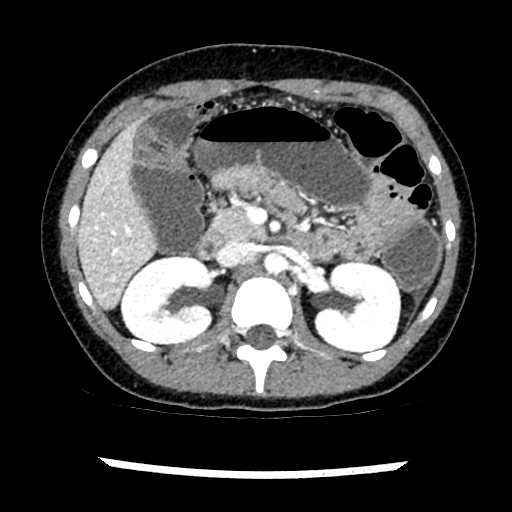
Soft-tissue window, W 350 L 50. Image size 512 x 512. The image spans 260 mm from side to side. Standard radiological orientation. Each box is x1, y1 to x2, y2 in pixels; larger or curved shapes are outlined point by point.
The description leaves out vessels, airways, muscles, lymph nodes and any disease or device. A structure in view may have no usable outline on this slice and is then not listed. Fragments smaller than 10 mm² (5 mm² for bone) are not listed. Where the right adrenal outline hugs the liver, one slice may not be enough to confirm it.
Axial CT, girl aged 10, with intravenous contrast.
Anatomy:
[{"structure": "liver", "location": ["outline [133, 122, 137, 125, 132, 134, 128, 180, 153, 236, 155, 249, 130, 276, 116, 304, 105, 309, 94, 296, 82, 266, 80, 221, 88, 186, 100, 160, 112, 142]"]},
{"structure": "right kidney", "location": ["outline [167, 257, 188, 257, 199, 261, 207, 270, 208, 285, 205, 289, 181, 287, 171, 294, 165, 309, 175, 313, 183, 306, 199, 305, 210, 312, 211, 319, 209, 326, 191, 339, 157, 344, 141, 339, 129, 330, 122, 316, 121, 302, 126, 288, 137, 273, 149, 264]"]},
{"structure": "large intestine", "location": ["outline [208, 99, 216, 100, 219, 108, 197, 122, 189, 138, 178, 148, 183, 162, 201, 181, 204, 225, 193, 252, 162, 252, 132, 185, 133, 148, 146, 149, 158, 138, 160, 127, 153, 120]", "outline [344, 105, 364, 106, 387, 116, 404, 133, 404, 142, 375, 161, 358, 156, 353, 151, 346, 135, 334, 125, 331, 119, 332, 111]", "outline [417, 219, 427, 221, 434, 228, 439, 237, 441, 254, 437, 269, 432, 277, 421, 287, 406, 290, 383, 263, 382, 252, 396, 235]"]},
{"structure": "gallbladder", "location": ["x1=134 y1=124 x2=158 y2=146"]},
{"structure": "small intestine", "location": ["outline [261, 106, 288, 108, 309, 116, 364, 162, 377, 163, 400, 146, 411, 145, 432, 187, 429, 208, 390, 237, 371, 261, 345, 260, 338, 247, 331, 250, 328, 261, 319, 260, 314, 230, 319, 227, 343, 232, 359, 230, 361, 208, 358, 205, 337, 207, 303, 195, 306, 207, 299, 214, 254, 191, 218, 191, 202, 173, 196, 160, 194, 144, 208, 122, 230, 112]"]},
{"structure": "duodenum", "location": ["x1=197 y1=229 x2=225 y2=259", "x1=288 y1=232 x2=316 y2=260"]},
{"structure": "pancreas", "location": ["x1=210 y1=207 x2=266 y2=241"]},
{"structure": "spinal canal", "location": ["x1=247 y1=324 x2=275 y2=350"]},
{"structure": "left kidney", "location": ["outline [350, 262, 384, 269, 392, 276, 399, 291, 399, 320, 395, 335, 383, 347, 367, 352, 349, 352, 335, 347, 319, 334, 315, 325, 315, 317, 319, 312, 331, 308, 350, 313, 364, 299, 362, 296, 341, 293, 330, 283, 332, 270, 340, 264]"]},
{"structure": "bones", "location": ["x1=68 y1=206 x2=79 y2=226", "x1=78 y1=282 x2=92 y2=305", "x1=82 y1=149 x2=96 y2=167", "x1=132 y1=340 x2=154 y2=351", "x1=232 y1=278 x2=292 y2=331", "outline [242, 345, 249, 345, 257, 350, 265, 350, 273, 345, 277, 345, 286, 355, 286, 358, 282, 361, 272, 360, 269, 363, 263, 381, 263, 390, 261, 392, 258, 392, 256, 390, 255, 374, 250, 363, 247, 360, 240, 359, 237, 356, 237, 349]", "x1=363 y1=349 x2=385 y2=361", "x1=422 y1=298 x2=436 y2=318", "x1=429 y1=156 x2=440 y2=174", "x1=445 y1=220 x2=455 y2=240"]},
{"structure": "skin surface", "location": ["outline [230, 43, 308, 46, 350, 54, 379, 64, 413, 87, 457, 153, 469, 186, 475, 218, 475, 261, 469, 289, 459, 316, 439, 352, 417, 374, 388, 393, 323, 409, 285, 412, 211, 411, 153, 403, 124, 391, 99, 371, 77, 341, 54, 299, 42, 259, 42, 210, 54, 169, 76, 129, 110, 89, 138, 69, 185, 50]"]}]